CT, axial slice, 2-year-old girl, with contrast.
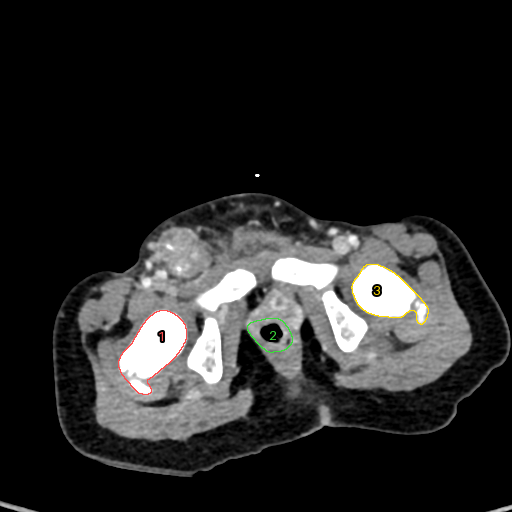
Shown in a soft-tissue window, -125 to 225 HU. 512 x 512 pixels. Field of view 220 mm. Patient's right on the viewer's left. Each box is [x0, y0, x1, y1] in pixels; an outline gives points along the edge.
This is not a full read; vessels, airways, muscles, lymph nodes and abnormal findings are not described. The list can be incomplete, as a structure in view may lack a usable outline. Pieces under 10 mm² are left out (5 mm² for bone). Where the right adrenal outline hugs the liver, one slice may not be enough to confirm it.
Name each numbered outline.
1: right proximal femur
2: rectum
3: left proximal femur
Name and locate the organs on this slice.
- Rectum: outline 265,318 278,318 282,320 288,327 292,336 292,342 286,349 273,352 266,351 250,335 247,330 247,325 250,322
- Right proximal femur: outline 159,310 170,311 183,321 186,328 186,339 176,356 147,380 151,392 142,394 138,393 121,374 118,360 145,320
- Left proximal femur: outline 366,264 378,264 391,270 421,298 428,308 427,317 422,324 417,322 416,313 413,310 401,317 378,316 366,312 357,304 351,286
- Other bones: outline 209,317 213,318 217,323 220,336 222,362 221,377 214,383 208,383 198,372 190,368 187,364 188,357 198,338 203,332 206,319; outline 238,270 242,270 249,273 252,275 254,280 253,285 241,297 232,301 222,302 213,311 202,306 197,301 204,293 220,284 229,274; outline 285,258 295,258 313,264 329,264 336,268 336,272 332,279 325,286 319,289 311,284 300,285 283,281 274,276 273,269 277,262; outline 329,290 331,290 335,296 354,314 361,318 367,326 356,347 351,351 346,352 337,344 322,299 323,294
- Skin surface: outline 239,193 272,195 331,220 371,224 407,216 424,216 442,223 462,242 510,318 510,359 462,403 446,424 427,433 395,434 329,428 192,475 133,471 85,457 66,438 55,402 52,336 64,298 84,278 127,265 149,233 170,216 203,202